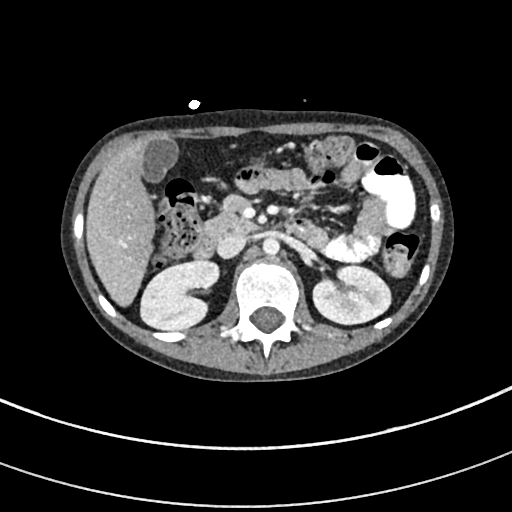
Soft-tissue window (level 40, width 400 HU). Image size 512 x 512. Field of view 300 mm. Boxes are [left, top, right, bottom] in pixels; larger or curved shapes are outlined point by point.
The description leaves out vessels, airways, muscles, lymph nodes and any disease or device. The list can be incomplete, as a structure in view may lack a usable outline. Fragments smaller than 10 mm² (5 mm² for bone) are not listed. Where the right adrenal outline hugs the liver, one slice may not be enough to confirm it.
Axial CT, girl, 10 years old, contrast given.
Anatomy:
Liver at outline 146,136 151,137 141,151 140,179 154,213 153,249 135,295 127,306 122,307 103,285 90,257 86,239 87,209 94,184 109,160. Right kidney at outline 198,260 214,262 219,268 219,277 211,286 191,289 185,293 207,304 204,317 197,323 180,330 161,330 145,323 140,316 140,302 144,289 152,278 170,266. Gallbladder: [142, 137, 179, 183]. Large intestine: outline 174,177 183,177 194,186 196,210 201,220 203,233 199,245 192,252 181,258 168,257 165,266 154,269 151,265 151,258 158,252 158,245 165,230 164,225 157,220 156,213 164,186 167,181; [304, 135, 354, 170]; [382, 231, 421, 278]. Duodenum: [193, 232, 216, 259]; [285, 218, 311, 239]. The pancreas is at outline 230,194 243,196 249,201 250,205 247,206 241,214 245,219 253,222 257,227 253,228 245,235 231,235 218,239 217,235 213,231 206,230 204,228 204,222 219,214 223,210 224,198. Small intestine: outline 363,141 374,143 382,154 393,154 401,162 413,184 417,208 410,227 387,232 378,253 361,262 331,259 306,242 315,225 324,229 330,238 340,233 351,233 362,199 369,194 360,185 360,180 302,190 261,188 252,195 242,192 233,181 236,171 247,165 282,169 299,167 307,176 319,170 342,169 356,146. Spinal canal: [254, 308, 281, 332]. Left kidney: outline 345,266 366,268 385,282 391,293 391,301 384,312 354,324 337,323 319,312 314,305 312,292 320,281 329,279 341,291 356,289 336,275 336,272. Bones at [74, 215, 82, 237]; [99, 296, 115, 316]; [154, 331, 184, 342]; outline 261,263 285,268 294,279 298,291 292,318 296,329 289,332 289,341 274,340 267,356 264,353 263,343 257,338 244,341 240,332 236,339 230,333 221,335 235,327 240,320 236,291 240,275 253,264 with a hole 263,305 277,308 286,317 285,322 269,334 261,332 248,319 256,308; [375, 318, 391, 328]; [420, 266, 429, 284]; [431, 205, 439, 220]. Skin surface: outline 234,108 335,110 375,116 404,128 435,161 447,188 453,213 453,248 449,264 439,288 421,316 396,341 372,357 341,371 308,379 251,383 199,379 157,365 123,347 98,324 78,294 62,253 60,226 68,188 88,151 103,136 130,122.